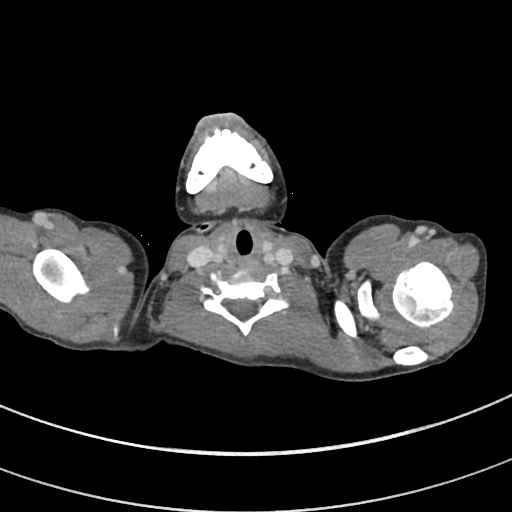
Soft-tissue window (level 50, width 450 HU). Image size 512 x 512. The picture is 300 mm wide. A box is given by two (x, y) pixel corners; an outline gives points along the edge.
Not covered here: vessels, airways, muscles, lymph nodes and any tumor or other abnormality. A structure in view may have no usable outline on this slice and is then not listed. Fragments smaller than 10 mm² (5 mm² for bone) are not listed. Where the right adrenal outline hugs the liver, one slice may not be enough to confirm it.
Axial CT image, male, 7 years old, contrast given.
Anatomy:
The spinal canal is at outline (240, 299) (248, 300) (253, 304) (254, 310) (250, 315) (240, 317) (232, 313) (230, 309) (231, 303) (235, 300). Esophagus at (238, 257)-(258, 270). Skeleton at outline (46, 249) (58, 250) (71, 260) (80, 273) (88, 289) (87, 291) (84, 293) (76, 293) (66, 302) (54, 297) (39, 283) (33, 273) (33, 264) (36, 256); outline (215, 129) (220, 131) (228, 129) (250, 143) (261, 159) (269, 166) (272, 179) (267, 183) (258, 182) (225, 165) (219, 169) (207, 185) (198, 192) (190, 193) (186, 189) (186, 181) (193, 159) (206, 137) (211, 137); outline (273, 273) (277, 277) (277, 285) (280, 290) (278, 292) (270, 285) (266, 285) (263, 289) (264, 294) (258, 298) (225, 297) (219, 303) (231, 315) (243, 323) (258, 314) (261, 307) (269, 299) (280, 299) (287, 304) (286, 307) (254, 321) (246, 334) (244, 334) (233, 322) (221, 314) (206, 309) (204, 306) (204, 302) (209, 299) (211, 300) (213, 296) (204, 293) (202, 291) (203, 287) (210, 289) (215, 295) (221, 293) (218, 284) (211, 277) (212, 274) (219, 280) (234, 284) (247, 281) (262, 283) (266, 280) (268, 275); outline (338, 301) (342, 302) (352, 315) (356, 331) (355, 336) (348, 335) (338, 323) (335, 314) (335, 305); outline (366, 282) (368, 282) (370, 285) (371, 299) (378, 314) (377, 317) (368, 317) (363, 315) (359, 308) (358, 290); outline (421, 262) (428, 262) (435, 266) (443, 274) (451, 289) (449, 299) (452, 307) (450, 312) (439, 321) (428, 326) (417, 325) (404, 317) (397, 310) (393, 300) (394, 286) (398, 276); outline (410, 346) (415, 346) (419, 348) (426, 354) (427, 357) (423, 361) (415, 364) (403, 364) (396, 362) (394, 359) (395, 353) (398, 350). Outer skin contour at outline (217, 113) (240, 117) (267, 142) (285, 181) (285, 223) (316, 246) (327, 246) (353, 224) (376, 215) (426, 220) (477, 237) (485, 249) (487, 276) (483, 312) (470, 340) (446, 360) (419, 371) (369, 381) (340, 381) (292, 368) (238, 365) (169, 344) (136, 350) (70, 349) (28, 332) (1, 311) (1, 207) (22, 211) (53, 208) (81, 218) (114, 224) (132, 234) (156, 265) (164, 258) (181, 228) (175, 205) (175, 186) (184, 150) (198, 123).